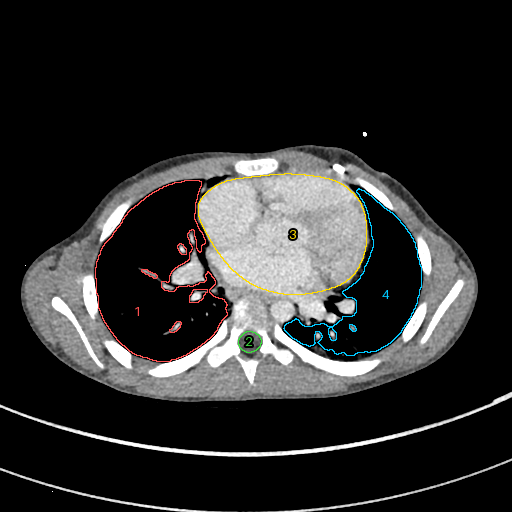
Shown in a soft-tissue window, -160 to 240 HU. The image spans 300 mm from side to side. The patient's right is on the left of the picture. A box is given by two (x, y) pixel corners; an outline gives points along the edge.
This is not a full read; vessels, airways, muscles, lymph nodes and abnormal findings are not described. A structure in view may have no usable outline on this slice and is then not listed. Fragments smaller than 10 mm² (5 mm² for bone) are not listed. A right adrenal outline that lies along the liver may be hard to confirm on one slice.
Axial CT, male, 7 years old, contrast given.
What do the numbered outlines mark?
1: right lung
2: spinal canal
3: heart
4: left lung
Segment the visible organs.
- Right lung: outline (184, 180) (201, 181) (194, 218) (205, 243) (199, 252) (194, 231) (190, 230) (187, 234) (192, 246) (189, 259) (176, 267) (169, 281) (162, 281) (161, 286) (169, 291) (178, 286) (192, 286) (203, 282) (208, 271) (215, 280) (209, 291) (224, 299) (227, 315) (214, 334) (197, 348) (170, 361) (156, 361) (129, 351) (104, 322) (98, 308) (95, 267) (102, 246) (131, 208) (159, 188) with a hole (194, 289) (207, 291) (197, 302) (190, 302) (189, 296)
- Heart: outline (284, 173) (335, 180) (360, 201) (366, 220) (365, 251) (355, 273) (340, 285) (305, 294) (283, 294) (257, 287) (228, 266) (202, 226) (198, 203) (215, 185) (235, 178)
- Spinal canal: (238, 331)-(261, 352)
- Esophagus: (256, 291)-(271, 300)
- Left lung: outline (358, 188) (392, 212) (410, 233) (421, 266) (421, 287) (410, 318) (390, 343) (376, 351) (336, 354) (317, 342) (322, 336) (318, 331) (314, 335) (315, 343) (308, 346) (292, 338) (283, 328) (295, 318) (305, 326) (320, 323) (332, 326) (342, 316) (351, 316) (356, 311) (356, 301) (346, 297) (342, 291) (360, 277) (373, 246) (368, 214) (356, 192)
- Bones: outline (54, 297) (58, 297) (69, 308) (87, 338) (95, 356) (101, 363) (102, 367) (99, 366) (89, 354) (84, 342) (73, 323) (64, 314) (53, 307) (51, 301); (82, 276)-(97, 317); outline (122, 204) (127, 204) (128, 206) (119, 222) (107, 236) (100, 240) (104, 224) (113, 212); outline (106, 341) (115, 342) (130, 354) (131, 366) (129, 368) (120, 363) (110, 353) (105, 344); outline (224, 321) (227, 329) (226, 334) (213, 346) (215, 348) (224, 345) (230, 338) (231, 330) (234, 326) (242, 328) (242, 331) (237, 337) (237, 345) (239, 348) (237, 356) (244, 361) (254, 360) (257, 362) (255, 374) (251, 383) (235, 355) (231, 355) (215, 367) (212, 366) (208, 362) (208, 356) (213, 349) (212, 347) (209, 348) (196, 363) (182, 372) (165, 377) (158, 377) (149, 373) (150, 370) (159, 365) (183, 358) (203, 346) (218, 332); (235, 301)-(247, 319); (236, 158)-(277, 175); outline (259, 329) (265, 330) (270, 342) (275, 346) (277, 350) (287, 351) (292, 355) (291, 360) (287, 364) (283, 364) (270, 352) (264, 354) (260, 351) (263, 342) (263, 337) (258, 332); outline (276, 324) (289, 338) (323, 358) (340, 362) (358, 362) (372, 360) (379, 361) (370, 370) (354, 376) (345, 376) (329, 372) (309, 362) (304, 361) (291, 348) (281, 342) (274, 334); outline (358, 179) (371, 184) (383, 193) (389, 200) (392, 208) (386, 206) (362, 186); outline (424, 303) (426, 307) (426, 312) (422, 322) (414, 334) (409, 339) (404, 340) (403, 332) (405, 327) (419, 306); (418, 238)-(431, 274); outline (458, 280) (461, 280) (463, 282) (461, 289) (443, 313) (429, 337) (422, 343) (421, 339) (426, 332) (434, 314)
- Skin surface: outline (304, 145) (347, 150) (395, 179) (469, 258) (477, 281) (475, 304) (459, 337) (435, 361) (393, 381) (337, 397) (164, 402) (118, 391) (76, 371) (54, 355) (36, 335) (24, 313) (21, 299) (22, 281) (28, 268) (42, 253) (75, 231) (117, 184) (155, 162) (182, 154) (265, 152)